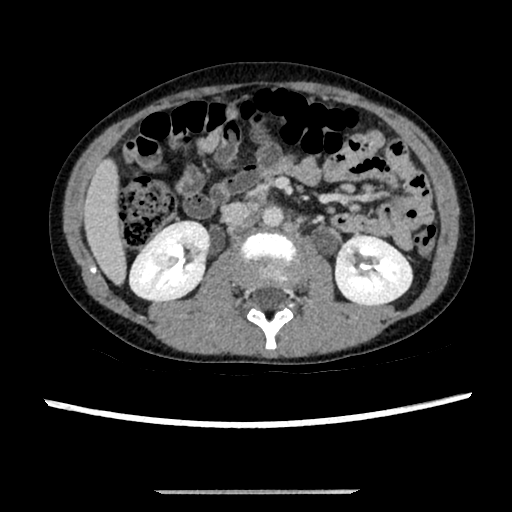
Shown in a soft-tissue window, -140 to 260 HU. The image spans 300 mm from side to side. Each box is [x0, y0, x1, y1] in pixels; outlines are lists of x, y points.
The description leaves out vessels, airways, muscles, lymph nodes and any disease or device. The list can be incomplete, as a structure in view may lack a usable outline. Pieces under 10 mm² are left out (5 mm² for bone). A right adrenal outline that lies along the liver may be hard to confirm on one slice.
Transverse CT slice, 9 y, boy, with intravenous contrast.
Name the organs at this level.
Liver, small bowel, large bowel, right kidney and left kidney.
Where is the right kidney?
Outline 182,220 201,224 210,239 201,280 193,289 174,299 154,301 139,297 131,289 128,280 135,257 162,229.
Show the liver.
Outline 108,157 113,160 117,169 115,223 126,265 121,286 115,285 99,266 88,244 84,228 84,203 90,180 99,163.
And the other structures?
- Small bowel: outline 243,93 251,95 252,104 265,115 268,129 286,154 310,156 317,160 319,167 326,158 342,150 348,135 362,132 366,127 378,128 388,139 401,138 408,146 415,166 429,179 436,210 435,216 412,234 412,248 400,249 390,236 337,231 330,226 329,219 343,212 376,216 376,207 393,192 388,185 375,180 320,181 309,187 281,172 220,205 208,218 187,216 182,209 182,198 174,186 182,168 193,162 202,171 206,183 201,193 207,196 212,184 234,175 243,163 255,160 253,151 259,146 247,136 251,126 248,121 239,123 241,147 235,160 226,168 196,150 173,150 166,139 159,143 167,162 166,171 149,172 123,161 123,143 138,132 140,121 149,112 170,110 181,102 200,97 233,101
- Large bowel: outline 144,173 169,184 177,197 178,205 175,215 167,223 141,247 132,249 125,245 120,236 116,197 120,188 133,177; outline 270,86 288,87 302,93 309,100 322,102 328,107 352,107 358,111 359,121 355,127 343,132 343,144 338,151 318,156 307,154 298,145 288,145 281,138 278,132 282,122 280,117 260,111 254,104 256,91; [414, 224, 438, 258]
- Left kidney: outline 359,235 370,235 385,241 411,266 413,272 411,284 397,298 381,304 360,304 348,299 338,288 334,275 338,251 347,240
- Bone: [242, 233, 295, 261]; outline 252,308 260,311 268,322 270,322 275,315 284,308 287,308 292,313 291,319 286,322 276,332 274,336 276,346 273,349 268,349 266,347 266,336 263,330 257,324 250,321 247,318 247,314
- Body surface (skin): outline 266,61 306,64 359,80 404,104 443,140 463,172 473,205 475,236 467,275 444,310 414,334 376,351 330,363 306,366 191,363 142,351 115,336 87,313 68,292 58,274 48,227 50,199 58,173 73,148 99,121 147,90 217,64